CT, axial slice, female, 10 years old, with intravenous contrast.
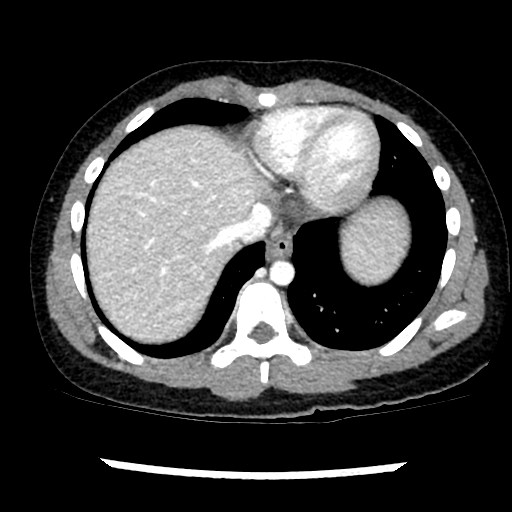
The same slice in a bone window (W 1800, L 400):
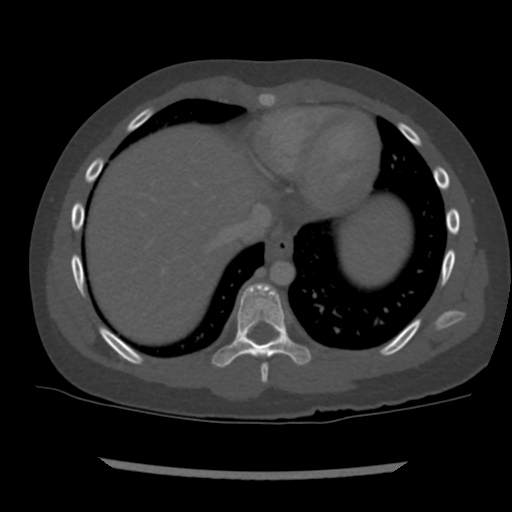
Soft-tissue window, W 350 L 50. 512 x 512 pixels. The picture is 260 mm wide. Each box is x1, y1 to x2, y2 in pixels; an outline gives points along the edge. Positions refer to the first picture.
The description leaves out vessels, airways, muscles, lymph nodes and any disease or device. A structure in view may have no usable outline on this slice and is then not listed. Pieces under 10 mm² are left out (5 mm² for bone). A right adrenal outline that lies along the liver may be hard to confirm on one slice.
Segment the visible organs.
The liver is at outline [188, 126, 209, 128, 234, 141, 252, 167, 277, 191, 279, 198, 276, 201, 256, 199, 250, 216, 236, 226, 239, 243, 221, 268, 195, 322, 173, 339, 144, 341, 119, 329, 96, 297, 87, 248, 88, 221, 98, 188, 120, 155, 152, 136]; outline [378, 197, 390, 198, 401, 205, 409, 224, 409, 243, 395, 271, 383, 281, 367, 285, 353, 279, 346, 270, 341, 255, 340, 233, 344, 223, 367, 200]. Right lung: outline [187, 98, 199, 98, 220, 102, 222, 104, 232, 104, 240, 106, 244, 109, 244, 112, 222, 123, 188, 121, 185, 123, 164, 125, 140, 137, 119, 152, 117, 151, 123, 140, 129, 134, 139, 128, 157, 112, 175, 102]; outline [258, 243, 263, 245, 263, 263, 237, 290, 231, 311, 220, 333, 212, 342, 196, 351, 171, 357, 150, 355, 137, 347, 167, 346, 192, 333, 202, 321, 226, 267, 245, 248]. Heart at outline [300, 105, 355, 108, 365, 113, 375, 126, 379, 137, 377, 171, 364, 200, 347, 213, 331, 215, 315, 209, 302, 198, 294, 182, 282, 180, 274, 183, 265, 177, 246, 151, 244, 129, 256, 117, 275, 108]. Spinal canal: x1=252 y1=323 x2=272 y2=343. Esophagus at x1=267 y1=233 x2=292 y2=259. The left lung is at outline [378, 116, 390, 122, 429, 167, 443, 201, 447, 232, 445, 249, 432, 293, 401, 330, 379, 345, 365, 349, 330, 347, 307, 333, 288, 300, 288, 288, 296, 277, 292, 255, 298, 231, 310, 223, 329, 224, 342, 273, 353, 285, 368, 290, 391, 282, 408, 260, 414, 244, 414, 222, 408, 207, 393, 193, 375, 189, 382, 152, 376, 125]. The skeleton is at x1=70 y1=201 x2=84 y2=231; outline [74, 254, 76, 254, 79, 257, 83, 270, 83, 283, 85, 294, 84, 297, 78, 290, 71, 271, 70, 260]; x1=84 y1=157 x2=103 y2=182; outline [101, 326, 107, 329, 140, 355, 143, 359, 142, 362, 140, 364, 135, 364, 122, 358, 102, 337, 99, 332, 99, 328]; x1=126 y1=108 x2=153 y2=131; outline [260, 282, 269, 284, 279, 295, 285, 314, 287, 335, 294, 343, 309, 350, 310, 360, 298, 365, 285, 354, 275, 353, 269, 357, 243, 354, 226, 366, 215, 366, 211, 362, 214, 354, 229, 345, 236, 336, 239, 296, 253, 284] with a hole [260, 320, 270, 324, 278, 333, 273, 339, 262, 344, 256, 343, 247, 336, 251, 328]; x1=258 y1=93 x2=275 y2=106; x1=260 y1=362 x2=268 y2=382; outline [418, 318, 420, 319, 419, 327, 403, 347, 390, 355, 383, 355, 380, 353, 380, 350, 383, 347, 387, 345, 407, 326]; x1=398 y1=122 x2=421 y2=145; x1=433 y1=166 x2=450 y2=190; x1=434 y1=310 x2=465 y2=329; x1=441 y1=249 x2=455 y2=285; x1=446 y1=208 x2=460 y2=234. Outer skin contour at outline [203, 60, 332, 60, 355, 64, 388, 76, 413, 90, 453, 123, 477, 157, 510, 235, 510, 300, 491, 353, 474, 375, 447, 391, 373, 409, 332, 411, 289, 419, 188, 419, 133, 409, 96, 397, 77, 388, 61, 374, 48, 355, 38, 331, 29, 272, 32, 231, 50, 176, 79, 128, 117, 94, 163, 68].